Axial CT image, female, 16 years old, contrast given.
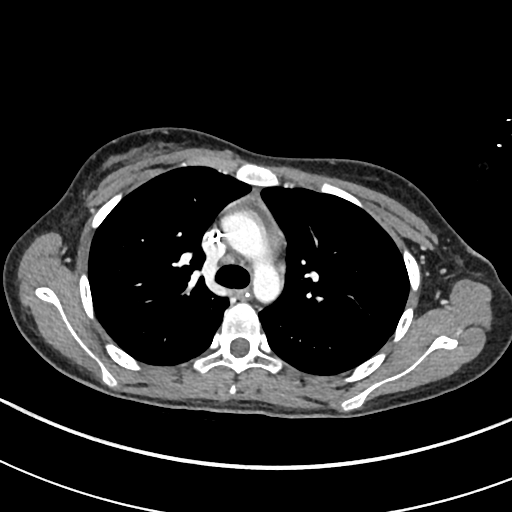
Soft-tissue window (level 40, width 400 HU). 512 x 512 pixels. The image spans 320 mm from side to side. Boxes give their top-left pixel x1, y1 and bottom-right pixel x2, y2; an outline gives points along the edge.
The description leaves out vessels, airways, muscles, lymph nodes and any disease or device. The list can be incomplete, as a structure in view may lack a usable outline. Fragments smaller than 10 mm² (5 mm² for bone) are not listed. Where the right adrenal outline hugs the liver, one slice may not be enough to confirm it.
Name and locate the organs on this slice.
Spinal canal at x1=230 y1=338 x2=249 y2=356. Right lung: outline [198, 166, 241, 182, 243, 193, 226, 203, 203, 232, 199, 245, 205, 258, 201, 266, 190, 273, 179, 295, 188, 296, 201, 278, 208, 290, 226, 298, 228, 305, 211, 342, 199, 354, 170, 365, 147, 363, 123, 349, 96, 314, 88, 277, 92, 240, 106, 217, 131, 192, 171, 170] with a hole [184, 251, 194, 253, 190, 264, 173, 268, 171, 263]; about 78.7 cm² on this slice. Left lung at outline [265, 188, 303, 188, 346, 200, 367, 213, 393, 241, 401, 255, 409, 289, 397, 324, 372, 355, 349, 369, 329, 374, 303, 371, 278, 355, 268, 342, 259, 314, 273, 304, 284, 289, 288, 241, 262, 198] with a hole [311, 269, 320, 275, 317, 282, 303, 276]; about 77.1 cm² on this slice. Thymus: outline [254, 188, 258, 189, 259, 196, 276, 225, 260, 207, 249, 200, 243, 200, 221, 214, 221, 211, 228, 204, 247, 195]; about 1.6 cm² on this slice. Esophagus: x1=234 y1=288 x2=253 y2=301. Right breast at outline [162, 140, 180, 142, 185, 145, 185, 149, 127, 163, 101, 174, 97, 170, 101, 162, 113, 154, 141, 144]; about 4.8 cm² on this slice. Skeleton: outline [40, 287, 47, 287, 55, 294, 59, 300, 67, 322, 87, 349, 102, 361, 104, 367, 115, 380, 114, 385, 108, 384, 104, 381, 102, 377, 101, 367, 73, 336, 57, 307, 51, 302, 43, 300, 36, 295, 35, 291]; x1=79 y1=275 x2=92 y2=317; outline [118, 195, 120, 196, 119, 200, 101, 222, 94, 227, 92, 225, 94, 216, 107, 202]; outline [109, 344, 115, 346, 131, 357, 139, 368, 135, 370, 129, 369, 117, 363, 108, 353, 106, 347]; outline [238, 304, 254, 311, 259, 325, 259, 333, 265, 336, 269, 351, 264, 350, 260, 342, 257, 348, 266, 356, 278, 361, 280, 367, 275, 372, 259, 366, 247, 367, 237, 372, 227, 365, 220, 364, 204, 372, 199, 371, 194, 364, 199, 358, 206, 358, 220, 348, 219, 344, 211, 347, 214, 337, 216, 334, 222, 333, 226, 312] with a hole [236, 337, 244, 337, 250, 346, 249, 352, 241, 358, 236, 358, 229, 352, 230, 342]; x1=237 y1=164 x2=277 y2=185; outline [324, 184, 333, 186, 348, 193, 354, 197, 360, 204, 359, 205, 334, 193, 323, 191, 322, 187]; outline [441, 335, 456, 340, 457, 345, 452, 349, 436, 348, 432, 350, 406, 373, 395, 379, 386, 381, 374, 388, 365, 397, 359, 406, 348, 409, 345, 409, 343, 407, 343, 402, 358, 395, 375, 383, 404, 372, 412, 366, 427, 351, 434, 340]; outline [380, 354, 383, 354, 384, 357, 381, 363, 372, 372, 357, 380, 346, 380, 354, 373, 360, 365]; outline [408, 309, 411, 309, 412, 311, 412, 319, 405, 333, 396, 341, 395, 334, 398, 323, 403, 313]; x1=404 y1=252 x2=419 y2=289. Outer skin contour: outline [164, 126, 198, 130, 273, 157, 347, 158, 375, 164, 402, 176, 427, 197, 456, 234, 493, 267, 510, 289, 510, 348, 482, 375, 448, 393, 372, 415, 339, 419, 287, 419, 282, 416, 166, 409, 101, 393, 65, 375, 26, 340, 14, 322, 1, 292, 1, 264, 18, 239, 62, 197, 84, 163, 99, 148, 130, 132].